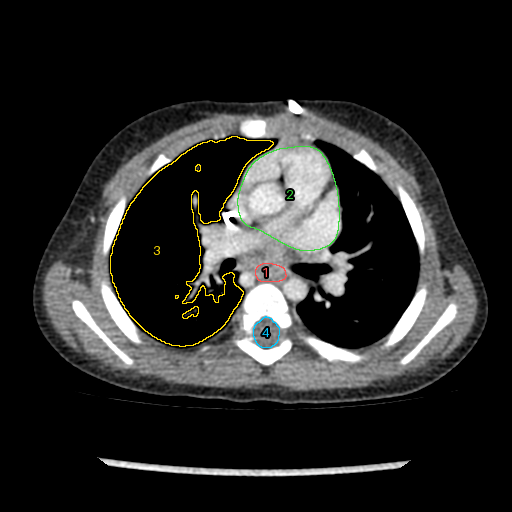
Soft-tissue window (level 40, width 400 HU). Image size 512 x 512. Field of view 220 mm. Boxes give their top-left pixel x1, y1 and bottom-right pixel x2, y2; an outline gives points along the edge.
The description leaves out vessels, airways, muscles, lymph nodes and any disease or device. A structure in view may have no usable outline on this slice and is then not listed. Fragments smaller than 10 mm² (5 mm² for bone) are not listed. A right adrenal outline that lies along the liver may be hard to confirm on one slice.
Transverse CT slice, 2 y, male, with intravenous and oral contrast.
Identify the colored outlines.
1: esophagus
2: heart
3: right lung
4: spinal canal
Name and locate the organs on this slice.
Spinal canal: outline [265, 316, 271, 318, 279, 327, 278, 340, 271, 347, 259, 346, 256, 343, 253, 336, 254, 325]. The right lung is at outline [231, 136, 270, 140, 273, 144, 245, 165, 219, 212, 219, 220, 203, 223, 198, 213, 198, 193, 195, 190, 192, 193, 191, 208, 200, 246, 200, 268, 195, 278, 186, 282, 191, 289, 182, 302, 191, 302, 202, 285, 205, 294, 212, 294, 217, 302, 218, 296, 224, 293, 222, 276, 229, 272, 234, 274, 233, 281, 243, 294, 225, 324, 212, 335, 193, 345, 171, 345, 145, 331, 124, 308, 110, 273, 112, 246, 130, 203, 159, 170, 197, 144]; about 32.9 cm² on this slice. Left lung at outline [321, 144, 341, 150, 383, 183, 399, 203, 417, 251, 417, 277, 406, 307, 383, 335, 357, 347, 324, 339, 306, 324, 298, 312, 298, 306, 308, 297, 325, 310, 331, 308, 346, 293, 349, 275, 357, 268, 354, 260, 374, 244, 371, 239, 354, 251, 333, 249, 344, 230, 344, 206, 332, 163]; about 22.4 cm² on this slice. Heart: outline [294, 146, 310, 146, 319, 150, 335, 181, 338, 230, 335, 239, 320, 249, 290, 247, 246, 225, 238, 212, 238, 193, 251, 164, 268, 152]; about 15.6 cm² on this slice. Esophagus at x1=255 y1=263 x2=286 y2=281. Skeleton: outline [74, 301, 78, 301, 84, 306, 95, 324, 111, 342, 132, 361, 130, 364, 126, 363, 76, 314, 73, 308]; outline [103, 284, 109, 288, 134, 326, 135, 333, 139, 341, 136, 342, 130, 339, 120, 329, 112, 318, 102, 296, 101, 291]; x1=103 y1=199 x2=124 y2=252; x1=151 y1=155 x2=169 y2=171; outline [249, 338, 251, 338, 250, 341, 253, 344, 255, 344, 263, 350, 277, 347, 285, 340, 288, 340, 291, 345, 290, 348, 280, 358, 269, 364, 264, 364, 244, 351, 237, 344, 239, 340]; x1=242 y1=120 x2=265 y2=136; outline [262, 284, 270, 284, 281, 293, 287, 306, 286, 313, 290, 318, 290, 324, 286, 327, 281, 327, 270, 316, 263, 315, 254, 322, 250, 332, 248, 332, 243, 327, 243, 317, 247, 312, 244, 308, 244, 303, 248, 294, 254, 288]; outline [310, 338, 319, 340, 336, 348, 349, 352, 358, 356, 359, 359, 355, 361, 347, 361, 341, 359, 329, 360, 309, 343, 308, 339]; x1=355 y1=150 x2=375 y2=169; outline [422, 289, 425, 290, 424, 303, 415, 321, 399, 340, 387, 345, 390, 336, 403, 314, 417, 293]; outline [399, 187, 411, 199, 420, 216, 424, 233, 424, 243, 422, 249, 414, 234, 404, 209, 400, 197]; outline [451, 304, 455, 306, 456, 312, 454, 317, 439, 330, 409, 361, 406, 363, 402, 363, 402, 360, 428, 334]. Outer skin contour at outline [284, 99, 337, 100, 358, 104, 397, 124, 423, 151, 437, 175, 485, 289, 485, 323, 465, 357, 432, 384, 406, 395, 357, 403, 283, 404, 234, 403, 137, 393, 101, 381, 61, 356, 46, 339, 36, 319, 34, 281, 54, 230, 102, 148, 133, 121, 173, 104, 204, 100, 251, 102].